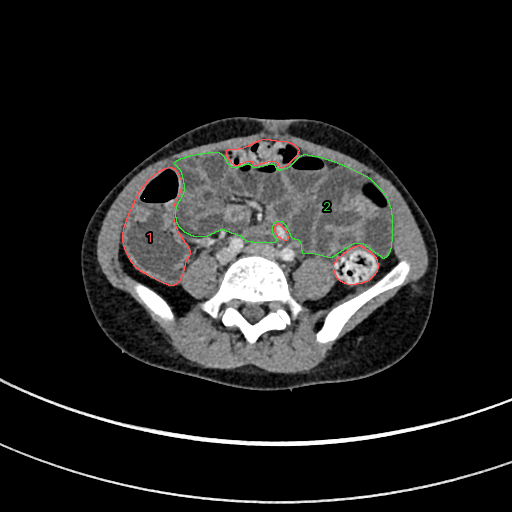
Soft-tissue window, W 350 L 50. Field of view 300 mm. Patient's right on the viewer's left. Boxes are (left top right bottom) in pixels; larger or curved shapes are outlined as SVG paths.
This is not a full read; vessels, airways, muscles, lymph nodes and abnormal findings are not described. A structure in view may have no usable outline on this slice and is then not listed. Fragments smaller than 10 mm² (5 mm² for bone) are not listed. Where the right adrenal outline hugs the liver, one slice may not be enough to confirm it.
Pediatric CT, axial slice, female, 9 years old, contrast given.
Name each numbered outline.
1: large intestine
2: small intestine
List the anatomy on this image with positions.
- Small intestine: outline M208 152L221 153L232 167L248 163L258 167L272 163L279 170L307 154L337 162L367 176L383 191L391 208L392 241L388 255L382 258L362 243H354L332 257L302 253L300 242L290 236L281 221L272 226L277 239L275 242L246 241L223 229L207 236L184 232L175 217L184 184L174 162Z
- Large intestine: outline M167 167L174 168L181 179V189L173 207V218L190 250L183 274L174 285L163 283L136 268L122 242L123 227L138 192L149 178Z; (226 139 299 167); (274 223 288 240); (333 245 378 284)
- Skeleton: outline M138 286H143L161 298L169 308L172 315L171 318L162 317L151 309L139 295L137 291Z; outline M253 256L272 261L277 265L285 278L289 296L299 306V310L294 313V307L288 299L284 301L278 299L253 302L233 297L227 301H222L217 307L216 315L213 316L204 308V305L219 291L229 268L238 260Z; outline M228 308L234 309L251 325L258 323L266 316L271 313H276L279 309H281L287 314L289 318V323H287L285 327L282 329L266 330L261 333L253 342H250L239 326L235 324L227 326L222 321V317Z; outline M401 262L406 263L408 270L400 284L380 292L361 305L348 318L334 339L325 342L318 340L317 334L323 328L328 314L333 309L374 286Z
- Outer skin contour: outline M233 117L316 120L346 131L385 163L425 216L437 249L431 310L417 342L388 368L354 381L286 391H252L144 363L121 350L100 327L86 295L81 266L82 242L92 215L110 191L158 149L198 126Z